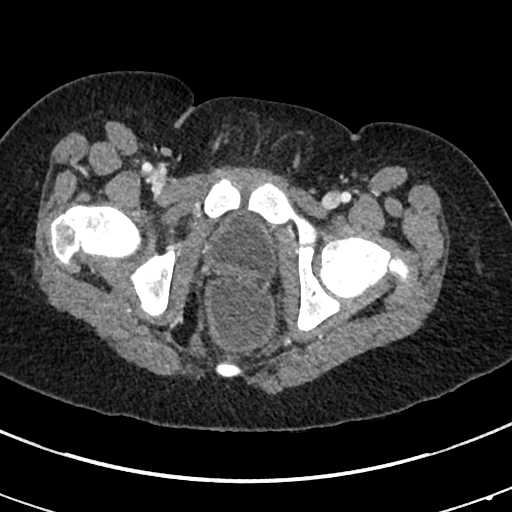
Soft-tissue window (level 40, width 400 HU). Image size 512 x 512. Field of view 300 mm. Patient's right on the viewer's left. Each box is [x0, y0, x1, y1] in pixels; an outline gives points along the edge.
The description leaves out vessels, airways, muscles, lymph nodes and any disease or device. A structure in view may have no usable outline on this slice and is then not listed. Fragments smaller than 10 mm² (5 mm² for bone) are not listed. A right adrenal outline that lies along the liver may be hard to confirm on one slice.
CT, axial slice, 7 y, boy, contrast given.
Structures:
- Right proximal femur: outline 77,205 87,208 111,207 119,210 135,225 140,238 138,248 126,257 101,256 78,249 65,263 61,262 52,250 50,224 67,209
- Urinary bladder: outline 239,210 252,212 266,226 273,242 276,258 274,277 270,278 254,272 219,265 208,261 203,256 206,244 219,224 226,216
- Rectum: outline 217,276 249,277 270,284 276,319 271,338 262,347 251,351 231,352 212,342 206,320 204,293 208,280
- Left proximal femur: outline 352,237 369,240 399,257 408,266 407,277 401,279 394,272 388,271 377,282 355,297 341,298 335,295 324,285 320,277 322,251 325,245 333,240
- Other bones: [131, 249, 174, 315]; [204, 179, 239, 217]; [218, 364, 238, 375]; outline 267,183 277,188 284,195 293,212 313,229 314,238 311,242 300,243 298,226 292,218 290,217 282,223 272,223 259,212 248,208 252,193; outline 301,247 311,247 313,250 311,272 321,288 339,304 339,308 336,312 308,330 300,329 297,324 301,304 301,287 298,268 299,254 297,250
- Outer skin contour: outline 118,70 169,74 204,100 238,96 294,104 320,112 351,128 379,121 410,124 455,145 477,166 510,212 510,363 442,397 389,417 315,431 254,435 164,429 126,417 100,415 70,407 3,381 0,377 1,133 55,88 83,76